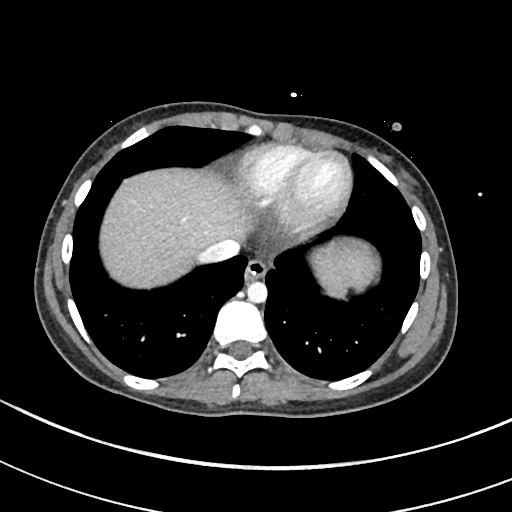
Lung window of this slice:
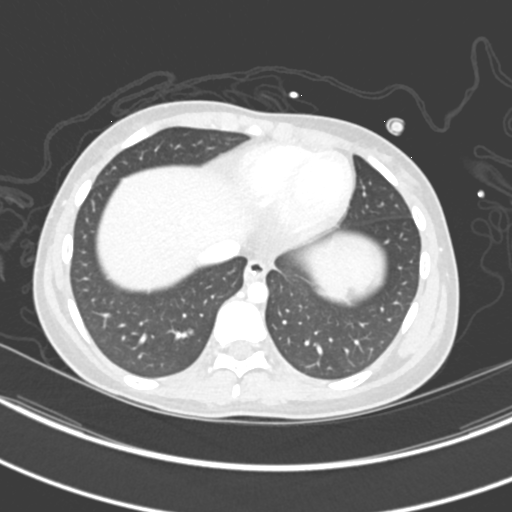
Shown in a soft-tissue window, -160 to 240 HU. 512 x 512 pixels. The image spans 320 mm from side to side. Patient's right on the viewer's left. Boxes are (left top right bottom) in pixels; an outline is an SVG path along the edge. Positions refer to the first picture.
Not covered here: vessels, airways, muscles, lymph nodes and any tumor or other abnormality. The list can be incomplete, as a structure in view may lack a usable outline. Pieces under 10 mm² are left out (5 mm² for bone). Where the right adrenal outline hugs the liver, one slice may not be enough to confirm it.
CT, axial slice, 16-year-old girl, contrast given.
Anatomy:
Right lung: outline M171 126L240 132L243 141L202 165H166L123 177L111 194L97 229V257L101 268L105 276L121 288L150 292L171 286L202 266L241 256L243 284L217 310L203 350L188 367L161 377H142L113 363L98 348L82 320L70 284L74 222L96 177L119 152Z with a hole M176 331H184L187 335L176 338Z. Liver: outline M172 168L214 170L254 208L260 217V226L243 244L233 238L209 243L197 253L189 270L163 285H124L108 273L100 249V232L106 210L126 179Z; outline M338 237L360 240L367 244L375 254V273L365 285L325 288L316 277L312 265V252Z. Heart at outline M276 139L339 152L346 158L351 173L347 203L334 222L288 244L279 239L263 214L241 190L213 165L234 152Z. Vertebral canal: (229 340 251 359). Esophagus: (244 258 268 282). Left lung: outline M354 155L372 166L405 201L421 239L419 281L399 330L372 363L340 379H320L293 367L274 344L264 319L268 299L266 275L276 269L275 261L280 255L298 250V257L317 292L330 300L349 304L382 282L384 256L378 246L361 235L335 231L354 190Z. Spleen: (328 289 347 298); (356 288 364 292). Left breast: outline M373 147L384 150L401 162L421 184L425 191L424 195L419 196L396 175L376 155L372 149Z. The bone is at (61 234 72 262); outline M68 300H71L75 305L81 319L83 328L89 340L88 341L80 333L72 319L68 308Z; (75 180 90 205); (122 128 147 147); (124 375 157 389); (214 301 265 345); outline M259 351L263 353V357L268 365L265 368L254 367L238 376L233 370L229 368L214 367V363L219 354H225L236 360L241 361Z; (232 385 239 397); (249 126 260 134); outline M365 371H369L370 374L361 383L352 388L340 390L334 389L329 385L331 383L343 380Z; outline M371 157L382 164L394 176L397 181V184L392 183L370 162L369 158Z; (402 303 418 332); (412 206 425 230); (420 252 430 278). Body surface (skin): outline M173 102H219L272 115L305 114L347 122L390 142L423 175L441 209L453 252L457 273V321L447 354L422 383L396 399L342 415L186 417L101 389L85 379L56 350L44 330L34 299L36 256L52 205L74 165L109 128L137 112Z.